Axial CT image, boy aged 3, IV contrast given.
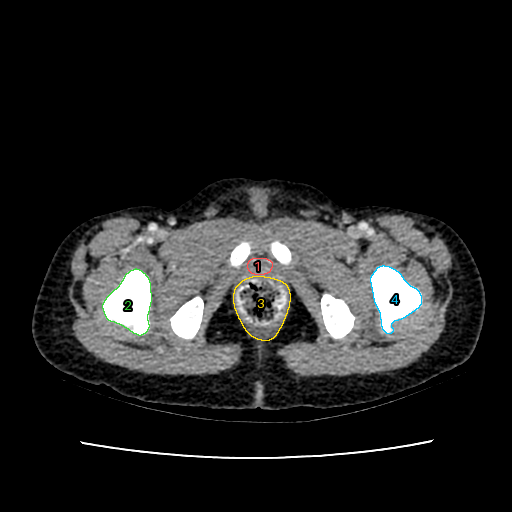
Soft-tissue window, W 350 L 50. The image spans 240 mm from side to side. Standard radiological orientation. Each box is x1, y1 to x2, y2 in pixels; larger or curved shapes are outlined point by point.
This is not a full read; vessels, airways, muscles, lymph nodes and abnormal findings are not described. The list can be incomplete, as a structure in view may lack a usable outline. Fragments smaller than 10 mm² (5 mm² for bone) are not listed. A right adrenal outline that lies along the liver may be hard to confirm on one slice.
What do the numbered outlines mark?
1: prostate
2: right proximal femur
3: rectum
4: left proximal femur
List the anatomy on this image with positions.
[{"structure": "right proximal femur", "location": ["x1=102 y1=268 x2=151 y2=335"], "area": "5.0 cm²"},
{"structure": "rectum", "location": ["outline [252, 276, 264, 276, 280, 280, 289, 289, 290, 301, 287, 313, 276, 335, 269, 340, 261, 340, 251, 336, 243, 327, 234, 308, 233, 293, 235, 287, 242, 280]"], "area": "6.4 cm²"},
{"structure": "prostate", "location": ["x1=247 y1=258 x2=272 y2=274"]},
{"structure": "left proximal femur", "location": ["x1=370 y1=265 x2=421 y2=333"], "area": "4.8 cm²"},
{"structure": "other bones", "location": ["x1=170 y1=297 x2=203 y2=338", "x1=230 y1=242 x2=250 y2=265", "x1=271 y1=242 x2=291 y2=263", "x1=320 y1=294 x2=354 y2=338"]},
{"structure": "skin surface", "location": ["outline [229, 178, 298, 182, 345, 205, 397, 208, 430, 216, 447, 225, 471, 254, 484, 291, 483, 322, 470, 355, 457, 367, 382, 399, 331, 409, 280, 411, 208, 410, 145, 402, 79, 380, 48, 362, 34, 339, 33, 313, 44, 276, 66, 236, 94, 217, 138, 206, 172, 207, 204, 187]"]}]